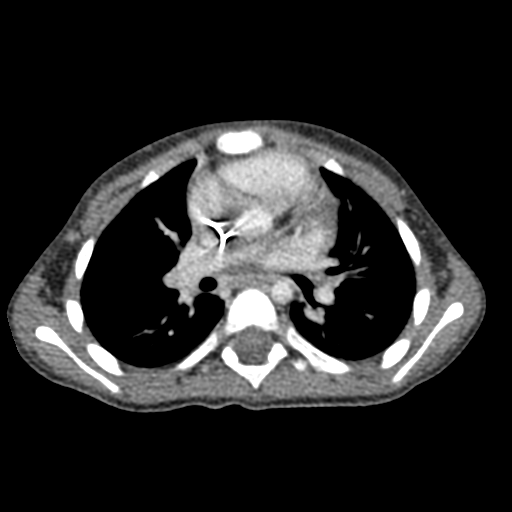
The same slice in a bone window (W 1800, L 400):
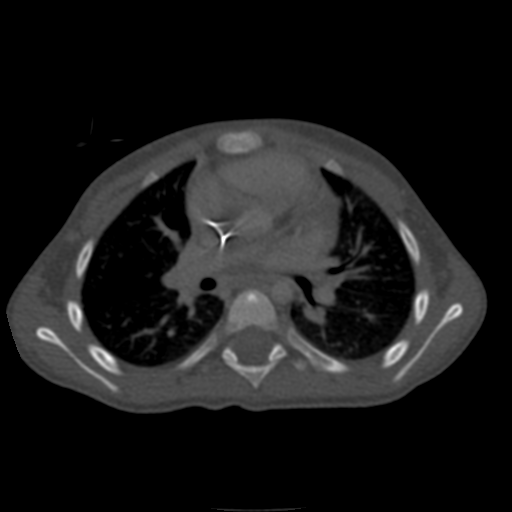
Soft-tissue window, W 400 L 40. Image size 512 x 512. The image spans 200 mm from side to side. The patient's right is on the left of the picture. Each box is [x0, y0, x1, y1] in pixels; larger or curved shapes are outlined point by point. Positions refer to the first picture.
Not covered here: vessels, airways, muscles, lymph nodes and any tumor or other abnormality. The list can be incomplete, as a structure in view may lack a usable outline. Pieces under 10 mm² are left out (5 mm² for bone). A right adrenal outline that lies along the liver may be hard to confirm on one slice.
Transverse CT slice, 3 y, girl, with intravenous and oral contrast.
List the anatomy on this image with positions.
Spinal canal at outline 245,332 260,333 264,336 266,340 267,346 265,354 258,361 245,361 242,359 238,352 237,340 239,336. Right lung: outline 189,161 194,165 184,188 185,214 190,231 188,238 183,242 178,232 167,226 158,215 153,218 156,228 177,251 176,261 161,276 161,282 177,293 175,301 187,308 190,319 196,313 196,299 202,294 217,297 223,309 209,331 183,355 160,365 136,365 116,356 95,336 84,314 82,284 96,245 108,226 140,192; [200, 278, 215, 291]. Left lung at outline 322,170 348,180 379,207 396,230 413,270 415,289 403,326 388,345 356,359 320,348 300,331 290,315 292,306 298,305 308,321 322,327 326,322 326,311 336,303 336,289 345,280 365,278 363,272 368,268 350,264 342,271 335,271 341,263 332,251 338,240 342,201 324,178 with a hole 358,232 362,234 360,246 369,244 372,247 364,256 352,253. Heart at outline 261,150 292,154 308,162 319,173 333,199 336,215 333,241 324,253 305,264 265,268 230,259 205,246 197,238 188,219 188,185 203,165 225,156. Esophagus at [236, 271, 266, 285]. Bones at outline 40,326 48,327 55,332 69,350 79,360 115,385 117,387 117,390 112,391 99,379 88,373 66,351 59,346 41,340 35,334 37,328; [66, 301, 82, 331]; [75, 240, 93, 277]; [88, 345, 120, 374]; [144, 172, 157, 185]; outline 213,334 215,334 216,337 216,341 213,347 197,361 183,367 181,364 205,343; outline 246,131 251,131 258,135 261,143 257,147 244,152 234,153 226,152 219,147 219,138 224,134 239,133; outline 276,344 280,344 286,353 284,356 277,360 275,365 261,379 256,387 252,384 249,379 228,365 222,357 224,349 228,347 236,355 239,364 243,366 263,366 268,363 268,354 273,346; outline 249,288 266,297 270,302 275,315 275,326 273,328 266,329 262,326 252,323 241,329 229,332 226,327 228,325 230,306 241,293; outline 290,328 300,338 315,349 342,363 345,366 345,369 338,373 332,373 325,371 318,366 313,365 308,358 294,347 288,340 287,334; [296, 362, 304, 369]; [325, 159, 341, 173]; [383, 340, 408, 367]; outline 456,302 462,305 462,313 458,317 445,324 434,335 421,355 403,376 395,381 394,377 396,374 418,352 428,336 438,324 446,310 450,305; [398, 221, 420, 262]; [414, 290, 429, 324]. Skin surface at outline 264,118 297,120 340,132 380,154 405,179 471,267 483,290 485,305 481,322 465,348 444,369 403,395 359,407 187,407 150,413 130,411 59,385 32,368 18,348 12,332 8,315 10,302 20,281 88,187 119,160 165,136 214,122.